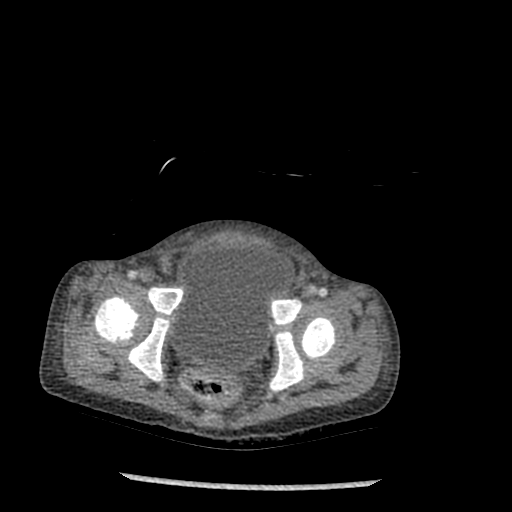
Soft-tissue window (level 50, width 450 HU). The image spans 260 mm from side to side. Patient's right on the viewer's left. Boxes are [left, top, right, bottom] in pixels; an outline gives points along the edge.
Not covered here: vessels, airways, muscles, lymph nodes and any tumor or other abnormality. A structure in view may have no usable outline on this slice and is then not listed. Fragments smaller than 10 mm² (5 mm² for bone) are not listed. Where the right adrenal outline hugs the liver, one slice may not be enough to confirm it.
CT, axial slice, male, 3 years old, with intravenous and oral contrast.
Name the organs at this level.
Bladder, rectum, head of the right femur and head of the left femur.
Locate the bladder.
Outline 214,245 245,245 270,250 281,255 291,269 287,289 268,306 265,351 256,362 244,368 189,363 178,354 171,340 172,327 183,301 180,265 197,250.
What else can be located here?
Rectum: [177, 367, 245, 411]
Head of the right femur: [95, 297, 137, 342]
Head of the left femur: [301, 318, 334, 357]
Remaining bones: outline 157,318 162,318 168,321 168,326 164,335 160,352 159,362 161,365 161,378 159,380 149,377 128,359 131,350 140,344 151,333 154,321; [148, 288, 182, 314]; outline 284,332 289,332 292,337 291,339 293,343 293,350 302,362 301,366 303,369 303,376 300,380 295,383 292,383 282,389 274,390 271,388 270,383 278,371 280,360 278,345 276,342 276,335 278,333; [272, 300, 301, 324]
Body surface (skin): outline 221,219 252,221 279,230 302,244 330,270 371,286 381,294 393,315 400,349 395,387 381,409 361,419 299,437 265,443 230,444 207,441 89,409 60,399 44,387 40,378 40,358 48,313 58,284 72,267 88,260 127,256 185,227